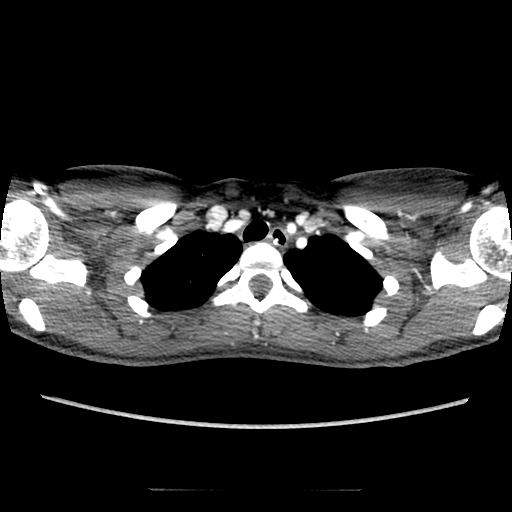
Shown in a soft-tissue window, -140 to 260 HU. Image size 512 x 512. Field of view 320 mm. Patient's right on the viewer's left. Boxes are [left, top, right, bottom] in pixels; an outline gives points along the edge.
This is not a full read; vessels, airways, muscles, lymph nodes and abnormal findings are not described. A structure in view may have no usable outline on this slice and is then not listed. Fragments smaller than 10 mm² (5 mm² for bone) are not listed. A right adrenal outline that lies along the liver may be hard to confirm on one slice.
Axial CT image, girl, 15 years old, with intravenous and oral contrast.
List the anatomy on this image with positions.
Vertebral canal: outline 259,273 267,275 272,283 271,289 262,296 255,295 249,287 250,279
Right lung: outline 197,228 232,232 242,250 241,255 220,278 214,293 203,306 182,313 158,312 144,299 140,284 142,270 151,260 172,247 183,234
Left lung: outline 326,235 334,236 346,244 381,279 379,290 371,299 368,309 362,313 338,313 322,309 311,301 284,262 285,255 291,250 303,250 311,238
Esophagus: outline 277,224 282,225 288,235 289,240 286,249 280,249 268,240 268,236 272,228
Bone: outline 17,199 27,200 43,215 49,237 46,250 48,254 61,260 78,260 82,263 86,270 85,282 82,285 69,281 49,283 32,276 29,268 17,271 1,269 0,243 4,212 6,206; outline 25,298 32,300 37,306 43,320 44,327 42,329 36,329 31,326 22,315 20,311 20,303; [124, 266, 140, 284]; outline 130,296 136,296 145,302 147,305 148,314 146,316 140,315 130,306 128,302 128,298; outline 156,202 170,202 174,204 175,209 173,214 153,230 149,232 140,231 136,225 137,216 142,211 147,209; [154, 234, 176, 253]; outline 261,242 269,244 279,253 281,266 288,271 299,289 296,290 285,282 282,284 288,292 305,303 307,307 304,311 277,303 262,312 258,312 240,301 235,304 221,305 214,302 217,296 233,287 238,281 231,279 220,284 221,278 239,263 247,248 with a hole 258,273 268,276 273,284 269,293 261,301 253,296 248,287 250,278; outline 347,206 357,206 364,208 376,215 385,225 387,237 385,239 375,239 370,236 366,231 354,224 346,215 345,208; outline 348,236 353,237 368,249 371,253 371,257 367,258 356,251 349,244 347,240; outline 375,308 383,308 385,310 384,316 376,324 366,325 364,323 366,315; [384, 276, 398, 295]; outline 496,206 506,210 509,223 510,278 503,279 487,272 485,279 472,287 445,284 436,288 431,274 431,263 435,254 439,252 453,264 461,264 470,258 472,256 470,250 472,227 482,214; outline 488,305 499,306 502,311 502,316 500,320 490,329 484,333 476,334 474,333 474,326 478,315
Body surface (skin): outline 89,164 153,168 197,183 228,178 319,183 355,172 423,166 491,175 501,187 510,212 511,228 510,299 499,331 491,342 482,347 442,359 404,367 364,369 248,357 128,367 91,362 37,345 14,331 1,298 1,211 12,179 20,169 60,170